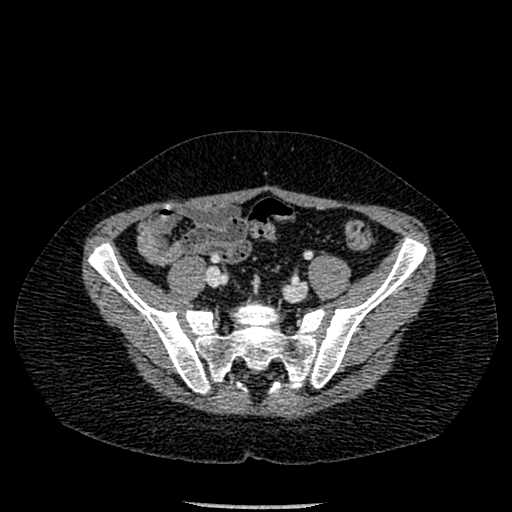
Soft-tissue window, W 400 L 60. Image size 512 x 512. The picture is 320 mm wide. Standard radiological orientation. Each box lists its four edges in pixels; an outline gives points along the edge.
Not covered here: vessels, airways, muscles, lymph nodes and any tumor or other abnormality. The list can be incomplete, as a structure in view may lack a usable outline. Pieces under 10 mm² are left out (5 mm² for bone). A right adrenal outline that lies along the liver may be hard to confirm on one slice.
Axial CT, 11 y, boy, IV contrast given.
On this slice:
[{"structure": "small intestine", "location": ["outline (221, 203) (234, 204) (240, 209) (245, 236) (251, 242) (251, 250) (242, 261) (227, 263) (216, 253) (198, 252) (181, 255) (165, 265) (157, 266) (139, 254) (135, 233) (138, 225) (148, 216) (174, 207)"], "area": "22.0 cm²"},
{"structure": "large intestine", "location": ["left=246, top=197, right=296, bottom=240", "left=345, top=220, right=373, bottom=251"], "area": "8.8 cm²"},
{"structure": "bones", "location": ["outline (106, 243) (131, 289) (151, 308) (175, 312) (180, 328) (193, 345) (199, 335) (187, 320) (186, 312) (189, 310) (210, 312) (213, 329) (210, 334) (225, 336) (234, 332) (234, 319) (241, 308) (264, 306) (280, 319) (278, 332) (283, 337) (298, 334) (305, 315) (322, 310) (324, 314) (317, 328) (304, 333) (315, 341) (315, 354) (308, 365) (308, 375) (298, 387) (293, 387) (281, 359) (273, 357) (266, 366) (258, 369) (249, 366) (240, 355) (231, 362) (220, 381) (211, 377) (204, 365) (203, 373) (209, 387) (204, 393) (194, 390) (176, 369) (152, 323) (88, 261) (95, 249)", "left=270, top=382, right=279, bottom=391", "outline (407, 238) (425, 247) (423, 258) (394, 291) (366, 313) (352, 333) (337, 369) (320, 387) (314, 387) (310, 379) (319, 348) (325, 339) (335, 311) (361, 305) (376, 292) (388, 277)"]},
{"structure": "skin surface", "location": ["outline (230, 130) (303, 132) (347, 144) (370, 156) (433, 201) (469, 242) (493, 294) (497, 336) (472, 391) (452, 419) (432, 438) (384, 453) (314, 465) (282, 465) (255, 459) (226, 465) (193, 463) (135, 453) (87, 437) (66, 425) (39, 391) (16, 344) (14, 314) (24, 280) (46, 244) (82, 205) (155, 155) (190, 138)"]}]